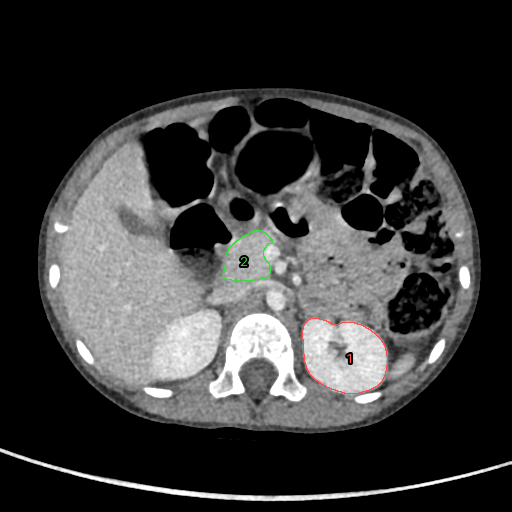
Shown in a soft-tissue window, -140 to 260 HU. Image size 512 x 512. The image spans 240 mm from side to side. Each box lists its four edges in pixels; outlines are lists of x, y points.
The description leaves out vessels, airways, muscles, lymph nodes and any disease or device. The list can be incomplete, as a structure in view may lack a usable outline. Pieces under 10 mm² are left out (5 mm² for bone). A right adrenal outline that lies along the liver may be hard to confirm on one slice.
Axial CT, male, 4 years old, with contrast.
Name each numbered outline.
1: left kidney
2: pancreas
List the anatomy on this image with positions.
- Liver: outline (130, 141) (137, 145) (139, 151) (154, 216) (145, 217) (134, 206) (119, 199) (111, 206) (111, 217) (128, 235) (162, 244) (184, 284) (201, 296) (199, 308) (170, 319) (157, 332) (150, 347) (149, 366) (153, 377) (148, 382) (122, 377) (94, 354) (72, 324) (62, 289) (62, 248) (72, 213) (103, 165); left=190, top=116, right=208, bottom=125
- Gallbladder: outline (119, 201) (125, 202) (131, 206) (143, 218) (156, 223) (161, 228) (161, 236) (158, 239) (143, 239) (136, 237) (121, 228) (115, 221) (112, 213) (115, 203)
- Large bowel: outline (274, 96) (291, 98) (388, 130) (417, 152) (423, 170) (442, 192) (446, 201) (446, 220) (456, 246) (450, 269) (452, 297) (438, 325) (421, 341) (396, 343) (386, 332) (387, 302) (403, 277) (414, 269) (414, 262) (403, 251) (398, 234) (386, 224) (383, 204) (368, 191) (336, 205) (320, 203) (312, 193) (317, 149) (312, 136) (302, 129) (265, 126) (251, 130) (231, 154) (218, 155) (212, 160) (216, 183) (207, 198) (182, 207) (168, 220) (157, 215) (142, 165) (138, 136) (149, 128) (169, 122) (181, 121) (201, 128) (225, 106) (242, 104) (251, 108) (258, 101)
- Right kidney: outline (207, 308) (217, 311) (221, 319) (218, 344) (210, 362) (203, 369) (189, 376) (168, 380) (159, 379) (152, 369) (151, 356) (154, 342) (160, 331) (173, 320)
- Duodenum: outline (198, 202) (212, 204) (223, 216) (234, 235) (225, 249) (219, 276) (211, 287) (202, 291) (193, 289) (186, 283) (168, 247) (168, 234) (172, 221) (183, 209)
- Stomach: left=218, top=190, right=258, bottom=227; outline (263, 128) (304, 132) (310, 137) (315, 150) (315, 163) (307, 177) (269, 201) (262, 201) (240, 188) (231, 175) (232, 161) (240, 145) (252, 132)
- Pancreas: left=222, top=230, right=272, bottom=281
- Vertebral canal: left=242, top=358, right=274, bottom=390
- Small bowel: outline (303, 190) (323, 207) (338, 206) (363, 193) (380, 202) (383, 222) (395, 233) (400, 250) (410, 260) (410, 267) (388, 296) (377, 323) (315, 315) (299, 305) (297, 292) (303, 282) (303, 268) (295, 250) (269, 227) (265, 215) (271, 204)
- Left kidney: outline (310, 318) (323, 319) (336, 325) (354, 322) (374, 332) (383, 342) (387, 355) (382, 381) (366, 391) (344, 393) (315, 380) (306, 368) (303, 354) (302, 329)
- Spleen: left=388, top=353, right=415, bottom=379
- Bone: left=49, top=265, right=60, bottom=287; left=54, top=223, right=67, bottom=232; left=76, top=340, right=93, bottom=363; left=144, top=387, right=171, bottom=397; outline (254, 313) (272, 316) (286, 329) (293, 352) (293, 374) (297, 382) (305, 388) (305, 393) (300, 399) (295, 401) (270, 392) (279, 373) (274, 363) (261, 351) (246, 360) (238, 370) (244, 388) (241, 393) (219, 397) (211, 393) (210, 383) (219, 377) (224, 368) (226, 349) (230, 345) (232, 331) (242, 318); left=355, top=392, right=380, bottom=403; left=428, top=340, right=444, bottom=362; left=456, top=232, right=462, bottom=237; left=459, top=267, right=469, bottom=288
- Body surface (skin): outline (237, 89) (327, 93) (396, 114) (418, 126) (440, 146) (465, 190) (477, 227) (480, 256) (479, 292) (471, 321) (456, 351) (431, 383) (406, 405) (379, 422) (329, 433) (284, 433) (198, 429) (151, 421) (123, 409) (93, 387) (70, 361) (47, 319) (38, 283) (40, 227) (54, 191) (77, 157) (103, 130) (133, 112) (190, 94)